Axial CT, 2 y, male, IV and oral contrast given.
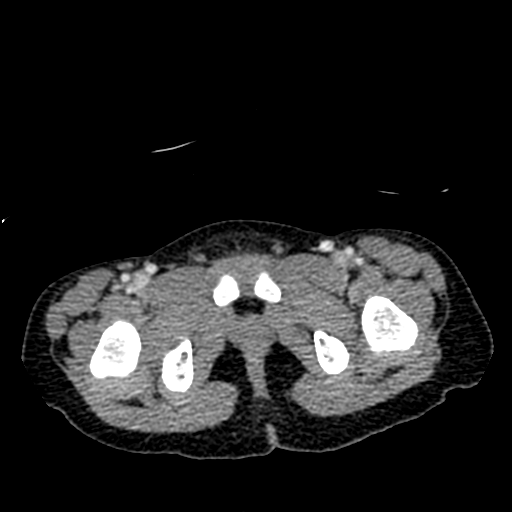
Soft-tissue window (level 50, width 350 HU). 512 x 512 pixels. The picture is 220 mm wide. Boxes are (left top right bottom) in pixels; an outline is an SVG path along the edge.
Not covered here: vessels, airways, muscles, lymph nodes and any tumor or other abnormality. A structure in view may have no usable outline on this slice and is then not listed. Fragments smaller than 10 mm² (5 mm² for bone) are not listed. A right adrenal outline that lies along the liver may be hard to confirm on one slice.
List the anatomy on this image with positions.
- Right proximal femur: (90 320 139 378)
- Prostate: (232 318 269 352)
- Left proximal femur: (361 296 416 353)
- Other bones: (162 339 193 391); (213 275 238 305); (255 273 280 301); (314 330 349 374)
- Outer skin contour: outline M225 220H263L322 232L387 228L412 232L430 240L459 269L486 320L491 349L482 372L470 385L422 415L330 451H280L237 459H198L130 452L88 437L45 399L26 366L23 338L36 300L54 281L74 270L144 254L194 229Z